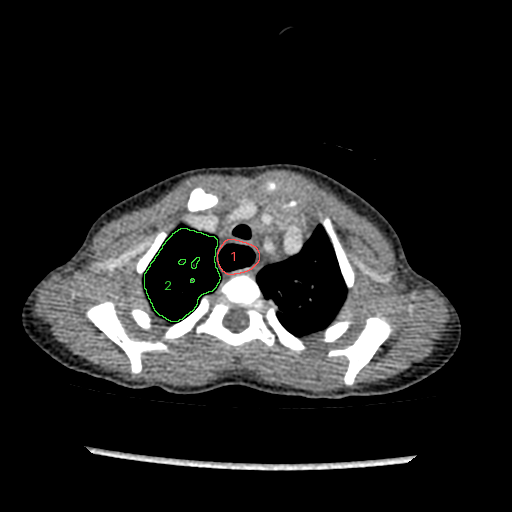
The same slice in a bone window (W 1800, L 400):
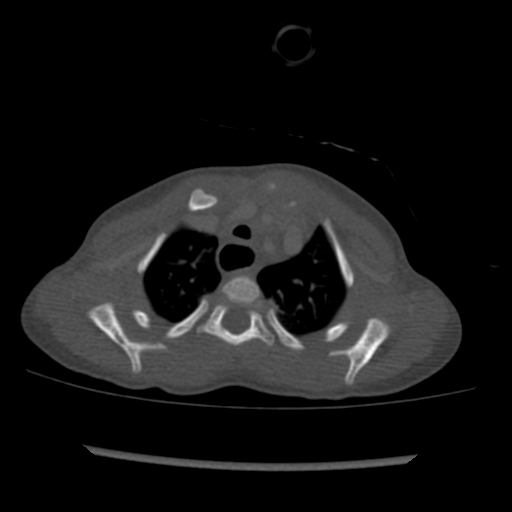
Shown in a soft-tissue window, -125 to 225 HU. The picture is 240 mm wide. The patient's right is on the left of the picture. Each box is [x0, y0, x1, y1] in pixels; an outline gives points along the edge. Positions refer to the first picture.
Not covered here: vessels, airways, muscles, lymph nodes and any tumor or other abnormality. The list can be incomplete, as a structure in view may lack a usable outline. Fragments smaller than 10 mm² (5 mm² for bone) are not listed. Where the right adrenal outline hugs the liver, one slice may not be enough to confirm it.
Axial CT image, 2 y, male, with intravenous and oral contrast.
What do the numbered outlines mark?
1: esophagus
2: right lung
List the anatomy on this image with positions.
Right lung: outline 180,228 201,232 217,239 214,261 220,279 212,291 198,298 192,311 178,321 170,321 154,310 144,288 144,273 165,241
Esophagus: [217, 239, 259, 274]
Spinal canal: [224, 306, 249, 332]
Left lung: outline 319,227 335,257 345,286 345,295 326,325 306,333 293,333 281,320 281,315 285,312 273,297 264,294 257,277 263,268 285,262 299,254
Bones: outline 105,302 109,302 113,306 115,315 124,333 130,341 151,344 159,342 165,346 164,349 142,350 139,353 141,369 138,372 132,371 131,362 126,352 106,335 88,316 88,312 93,307; [132, 309, 149, 328]; outline 162,232 166,235 165,237 145,268 141,272 139,272 137,270 138,262 148,252 156,238; outline 204,298 207,300 208,303 207,310 194,323 193,326 187,332 179,337 167,337 168,330 188,317 200,305 201,301; [188, 188, 217, 211]; outline 219,304 227,306 227,310 221,321 223,328 236,334 247,329 249,327 250,321 249,312 253,310 261,315 262,321 266,328 273,335 273,344 268,345 259,338 253,338 241,344 234,345 215,335 203,331 198,333 196,331 197,328 207,321 214,307; [222, 276, 259, 304]; outline 271,308 273,309 275,317 282,327 301,343 302,347 300,349 292,349 284,345 280,341 278,335 269,323 266,316; outline 327,219 353,273 354,281 353,284 350,286 347,284 342,273 332,239 324,225 324,221; [326, 322, 348, 342]; outline 372,317 382,319 387,324 389,327 388,334 378,346 368,362 355,375 353,382 350,384 346,383 344,378 350,361 348,357 344,354 329,355 329,353 335,350 344,350 352,346 365,329 367,321
Skin surface: outline 263,164 293,164 325,174 359,195 386,219 412,266 443,293 457,315 459,340 452,355 440,368 405,389 370,397 306,399 244,387 182,395 123,387 80,373 52,358 29,336 23,322 29,295 48,273 74,253 93,224 111,207 166,178 189,170